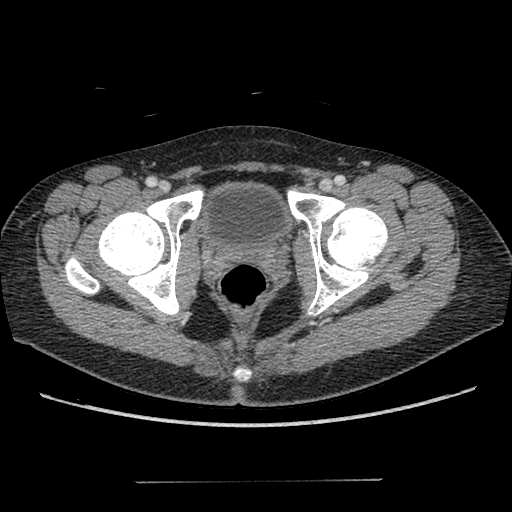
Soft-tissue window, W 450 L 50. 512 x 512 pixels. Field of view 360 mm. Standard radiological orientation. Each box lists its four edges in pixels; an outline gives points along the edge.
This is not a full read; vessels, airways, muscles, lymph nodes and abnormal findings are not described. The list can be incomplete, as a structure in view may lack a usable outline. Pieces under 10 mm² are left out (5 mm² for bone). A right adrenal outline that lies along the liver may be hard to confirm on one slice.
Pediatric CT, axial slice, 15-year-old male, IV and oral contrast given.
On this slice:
- Urinary bladder: outline (234, 181) (260, 182) (273, 187) (289, 210) (291, 230) (278, 241) (257, 246) (228, 246) (205, 239) (200, 229) (206, 196) (212, 188); 25.0 cm²
- Rectum: left=216, top=260, right=268, bottom=309; 9.7 cm²
- Right femoral head: outline (73, 257) (76, 258) (80, 267) (98, 283) (98, 288) (95, 292) (89, 293) (82, 291) (76, 288) (71, 283) (67, 274) (67, 266) (70, 259); outline (126, 212) (137, 212) (147, 216) (158, 226) (162, 235) (162, 254) (156, 264) (144, 273) (133, 275) (122, 273) (111, 267) (98, 251) (104, 229) (113, 219); 19.0 cm²
- Left femoral head: outline (350, 208) (363, 208) (375, 213) (382, 220) (387, 230) (387, 241) (382, 253) (370, 266) (364, 269) (353, 269) (342, 265) (333, 257) (328, 247) (328, 239) (333, 231) (334, 220); 14.2 cm²
- Other bones: outline (195, 190) (202, 193) (198, 214) (195, 219) (184, 219) (177, 233) (180, 237) (180, 252) (175, 275) (175, 296) (178, 310) (174, 314) (166, 314) (127, 283) (135, 275) (150, 271) (159, 262) (166, 264) (170, 260) (171, 243) (168, 230) (161, 222) (157, 224) (148, 215) (147, 208) (161, 200); left=233, top=370, right=241, bottom=377; left=243, top=370, right=251, bottom=377; outline (290, 191) (332, 197) (345, 204) (341, 213) (322, 226) (321, 244) (329, 251) (323, 257) (327, 262) (334, 259) (344, 267) (364, 270) (368, 275) (363, 283) (316, 315) (308, 313) (308, 304) (314, 298) (317, 287) (315, 264) (309, 241) (309, 227) (303, 219) (296, 218) (291, 212) (288, 201)
- Skin surface: outline (221, 126) (271, 126) (380, 150) (423, 166) (456, 185) (479, 206) (510, 246) (510, 295) (501, 321) (489, 331) (386, 383) (338, 399) (282, 409) (222, 408) (143, 397) (101, 382) (20, 342) (12, 331) (1, 296) (0, 272) (1, 226) (20, 199) (44, 178) (70, 166)